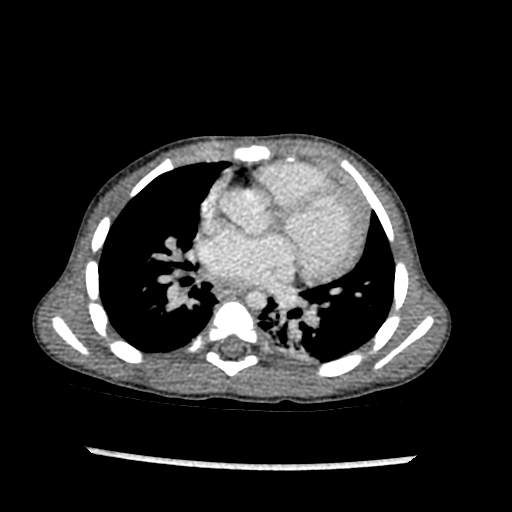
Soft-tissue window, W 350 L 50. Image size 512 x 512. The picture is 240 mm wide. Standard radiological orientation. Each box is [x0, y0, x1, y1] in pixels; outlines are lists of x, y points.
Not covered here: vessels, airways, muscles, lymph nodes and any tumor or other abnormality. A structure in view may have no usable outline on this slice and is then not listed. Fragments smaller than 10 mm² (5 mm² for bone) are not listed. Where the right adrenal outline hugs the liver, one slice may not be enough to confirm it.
Transverse CT slice, male, 2 years old, IV and oral contrast given.
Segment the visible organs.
Right lung: outline 219,162 225,166 217,173 197,206 195,234 189,245 184,248 178,237 167,235 163,239 163,250 152,251 146,260 162,262 168,269 154,279 165,288 165,300 152,303 146,309 148,312 159,308 159,315 163,316 182,307 188,312 199,311 202,305 199,294 203,293 208,305 207,320 181,345 162,350 141,349 114,326 102,299 99,268 108,234 128,204 159,176 186,166. Heart: outline 281,160 298,160 318,166 353,197 360,212 361,227 352,258 335,277 315,287 296,291 275,291 212,276 198,250 211,210 227,187 240,176 260,165. Esophagus at [216, 282, 243, 300]. Spinal canal at [221, 335, 243, 357]. Left lung: outline 374,217 385,235 393,264 389,308 379,326 363,342 349,349 333,345 320,353 315,347 310,348 304,343 304,335 308,331 312,341 322,335 322,321 326,312 336,297 345,290 336,282 352,272 363,257; [312, 287, 326, 301]. Bones at outline 56,317 62,320 76,339 85,348 86,353 82,353 76,349 58,333 53,326 53,319; [85, 263, 98, 298]; [89, 304, 106, 334]; [92, 219, 109, 249]; [112, 342, 139, 362]; outline 167,159 170,161 172,167 155,176 139,191 132,194 132,190 134,187 145,176; [190, 336, 203, 351]; outline 210,352 216,354 218,358 224,362 239,362 244,360 248,356 254,356 256,362 254,364 240,369 233,375 229,375 221,368 208,360 207,355; [210, 302, 256, 342]; [235, 146, 269, 161]; [321, 355, 359, 376]; outline 344,160 362,177 378,199 391,224 393,232 392,238 390,238 386,233 375,210 370,205 357,182 352,175 341,165 341,163; [374, 317, 398, 349]; outline 428,316 431,317 433,321 428,329 421,336 409,343 380,367 375,366 379,361 398,347; [394, 265, 408, 307]. Skin surface at outline 281,133 310,134 343,144 371,163 399,197 411,224 423,270 444,303 450,321 442,351 424,372 397,387 330,403 254,404 186,400 125,389 94,379 61,365 42,349 34,332 36,307 66,264 90,202 111,177 141,156 177,140 208,135.